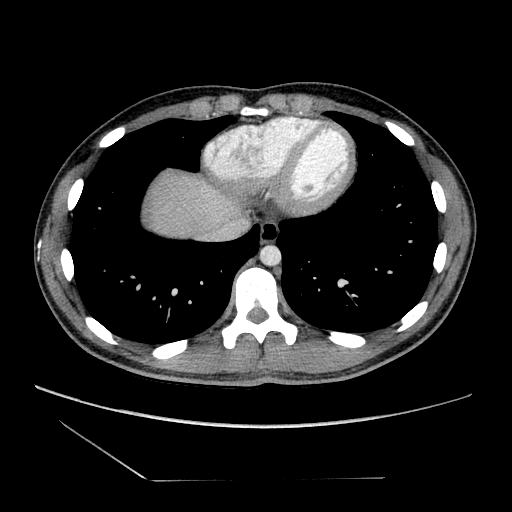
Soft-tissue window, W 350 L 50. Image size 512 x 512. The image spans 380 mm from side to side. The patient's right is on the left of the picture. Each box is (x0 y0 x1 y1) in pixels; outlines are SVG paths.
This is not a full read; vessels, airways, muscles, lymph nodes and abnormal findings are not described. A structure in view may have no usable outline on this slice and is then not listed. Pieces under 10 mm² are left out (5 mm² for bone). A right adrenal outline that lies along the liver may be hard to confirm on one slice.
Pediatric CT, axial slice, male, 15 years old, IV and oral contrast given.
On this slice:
- Spinal canal: (247 307 267 323)
- Right lung: outline M223 116L232 119L201 145L199 166L195 171L166 165L150 179L139 201L137 225L161 240L207 243L237 240L256 225L259 228L257 250L234 274L227 304L219 316L201 331L163 343H147L118 335L88 310L76 282L70 244L74 209L84 184L104 152L127 134L162 120L204 122Z with a hole M138 282L142 287L136 292L134 288Z with a hole M173 287L178 289L173 298L169 294Z with a hole M169 305L172 306V309L166 323L165 314Z
- Left lung: outline M331 112L355 116L380 126L404 144L412 152L429 185L437 214V244L421 296L398 319L369 331H340L313 325L290 306L282 290V252L276 243L280 223L315 216L330 209L353 184L358 172L356 141L343 125L329 115Z with a hole M339 277L350 283L339 288L335 284Z with a hole M345 288L359 296L355 299L357 306L343 291Z
- Heart: outline M279 115L335 122L354 142L356 159L353 175L336 200L321 211L302 216L289 215L263 190L237 191L218 183L204 172L202 150L211 138L230 127L259 125Z
- Esophagus: (260 222 277 243)
- Liver: outline M167 168L202 175L238 202L242 206V214L192 238H168L145 229L140 222L145 194L154 178Z
- Skeleton: (61 250 73 279); outline M79 179L83 183L81 192L75 205L71 209H69V191L74 183Z; outline M87 318H92L102 325L110 333L111 338L115 343L107 342L97 336L88 327L86 323Z; outline M121 127L123 128V134L117 140L107 146L100 145V142L107 134Z; (153 340 185 358); outline M250 268L265 270L275 281L277 312L285 322L296 328L293 343L288 344L285 336L280 331L271 330L261 342L253 334L242 332L236 336L232 348H227L224 345L222 331L233 322L237 314L235 302L236 281L244 271Z with a hole M256 298L269 314L266 320L258 324L246 319V314L254 306Z; (241 108 267 115); (330 332 364 348); outline M386 122H390L405 131L412 138L413 143L407 144L401 141L390 130Z; outline M422 302H426L427 304L425 311L422 315L409 327L399 331L398 329L403 324L402 318L415 306Z; (431 182 446 211); (434 243 446 272)
- Outer skin contour: outline M290 82L339 84L385 101L428 132L458 168L473 201L475 242L465 279L446 317L424 341L396 359L363 375L319 385H264L238 389L166 383L126 373L90 355L66 333L54 316L38 283L34 265V234L40 208L65 160L106 121L155 94L190 86L265 88Z